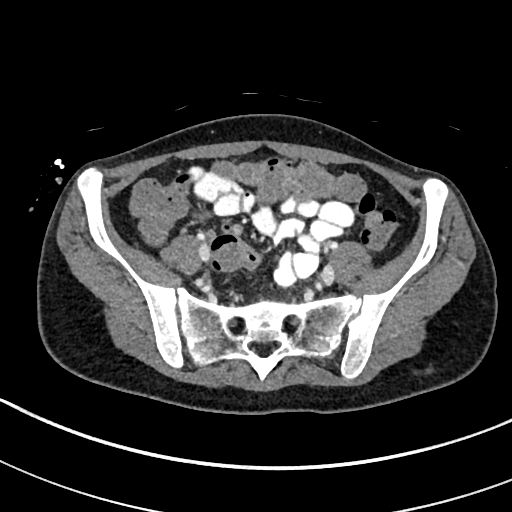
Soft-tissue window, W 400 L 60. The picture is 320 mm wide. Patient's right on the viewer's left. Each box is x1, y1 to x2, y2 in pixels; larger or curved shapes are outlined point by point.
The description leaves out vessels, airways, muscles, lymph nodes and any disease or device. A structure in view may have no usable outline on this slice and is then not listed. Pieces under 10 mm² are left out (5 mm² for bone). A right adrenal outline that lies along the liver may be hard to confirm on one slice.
Transverse CT slice, girl, 16 years old, contrast given.
On this slice:
[{"structure": "small intestine", "location": ["outline [193, 164, 247, 188, 253, 193, 254, 200, 265, 206, 281, 204, 290, 196, 302, 201, 316, 200, 321, 204, 330, 200, 342, 202, 353, 210, 354, 223, 341, 235, 325, 239, 320, 244, 319, 265, 311, 275, 283, 288, 273, 279, 274, 268, 284, 250, 303, 251, 296, 238, 285, 238, 274, 246, 270, 237, 255, 228, 247, 212, 216, 215, 199, 221, 192, 212, 197, 208, 211, 209, 213, 204, 193, 192, 193, 178, 188, 169]", "x1=233 y1=223 x2=244 y2=235"]},
{"structure": "large intestine", "location": ["outline [183, 171, 188, 172, 191, 176, 187, 191, 188, 212, 169, 230, 167, 240, 161, 248, 149, 247, 138, 233, 138, 219, 129, 212, 129, 197, 132, 186, 136, 181, 146, 176, 155, 177, 162, 186, 165, 186, 172, 181, 177, 173]", "outline [274, 156, 314, 163, 334, 177, 345, 173, 361, 176, 376, 198, 377, 210, 380, 212, 388, 206, 393, 208, 399, 216, 399, 226, 375, 253, 358, 239, 365, 219, 357, 213, 356, 202, 341, 201, 334, 196, 298, 199, 290, 194, 279, 203, 263, 204, 255, 199, 258, 189, 255, 186, 245, 185, 210, 170, 212, 162, 217, 159, 236, 164]", "x1=210 y1=222 x2=263 y2=273"]},
{"structure": "bones", "location": ["outline [90, 168, 102, 175, 100, 205, 106, 234, 141, 279, 173, 288, 177, 300, 179, 287, 200, 300, 235, 308, 266, 301, 298, 305, 346, 295, 362, 300, 365, 294, 386, 292, 411, 267, 424, 241, 427, 214, 424, 184, 429, 179, 437, 179, 446, 186, 447, 195, 433, 255, 406, 280, 387, 305, 367, 361, 357, 375, 346, 377, 341, 368, 348, 340, 348, 324, 361, 313, 360, 307, 349, 316, 339, 333, 338, 344, 328, 354, 285, 355, 261, 379, 243, 358, 214, 359, 206, 363, 196, 361, 182, 329, 177, 301, 174, 312, 182, 364, 174, 367, 162, 357, 141, 288, 128, 270, 95, 242, 90, 232, 85, 202, 78, 187, 78, 178] with a hole [289, 313, 301, 319, 288, 339, 280, 328, 282, 319] with a hole [234, 315, 246, 320, 248, 334, 245, 337, 233, 339, 226, 329, 225, 323] with a hole [274, 339, 282, 344, 267, 358, 258, 357, 246, 345, 251, 340, 265, 342]"]},
{"structure": "skin surface", "location": ["outline [241, 114, 291, 114, 328, 124, 399, 160, 436, 172, 455, 186, 487, 245, 497, 280, 497, 317, 493, 336, 485, 356, 473, 371, 436, 391, 364, 411, 335, 415, 320, 412, 220, 415, 183, 409, 96, 385, 73, 375, 52, 358, 38, 330, 36, 278, 46, 228, 54, 202, 66, 180, 94, 160, 125, 152, 195, 124]"]}]